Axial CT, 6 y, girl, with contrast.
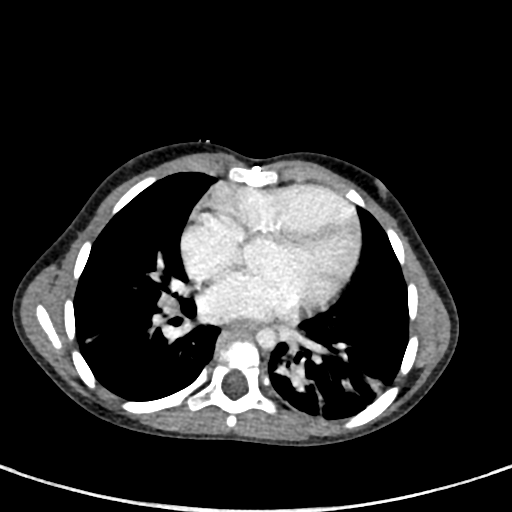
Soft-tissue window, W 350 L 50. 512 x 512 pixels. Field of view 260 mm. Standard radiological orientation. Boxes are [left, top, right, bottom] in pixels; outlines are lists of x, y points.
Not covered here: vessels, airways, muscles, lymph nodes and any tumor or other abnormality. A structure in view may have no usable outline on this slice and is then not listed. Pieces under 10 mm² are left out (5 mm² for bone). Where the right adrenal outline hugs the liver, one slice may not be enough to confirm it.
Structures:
[{"structure": "right lung", "location": ["outline 182,172 204,174 212,181 192,205 179,234 179,259 184,277 166,272 161,248 155,253 155,267 143,273 158,286 159,296 155,302 157,311 149,317 150,325 141,335 146,334 149,341 159,331 170,346 192,330 211,326 217,329 213,350 197,376 177,391 156,399 127,399 102,383 84,358 76,332 74,299 92,247 110,221 141,192 159,180 with a hole 102,329 103,333 96,340 90,344 83,342", "[181, 300, 195, 316]"], "area": "48.8 cm²"},
{"structure": "heart", "location": ["outline 302,183 317,184 331,190 344,198 355,211 360,245 355,266 344,286 319,309 292,319 225,315 209,308 192,285 181,255 182,234 197,205 223,185 274,188"], "area": "52.4 cm²"},
{"structure": "spinal canal", "location": ["[222, 370, 247, 398]"]},
{"structure": "esophagus", "location": ["[232, 319, 262, 331]"]},
{"structure": "left lung", "location": ["[290, 393, 317, 413]", "outline 361,211 368,212 381,227 397,259 407,292 407,342 399,367 389,383 369,375 360,367 357,369 356,379 372,394 367,401 352,384 351,375 343,374 336,366 343,391 360,398 363,407 351,415 328,417 325,408 330,406 316,380 307,375 307,364 321,366 326,359 333,359 352,366 347,350 353,346 344,341 325,345 317,341 304,324 336,306 352,290 356,275 361,270 364,274 368,271 367,261 363,266 365,240"], "area": "28.0 cm²"},
{"structure": "left nipple region", "location": ["[374, 178, 387, 201]"]},
{"structure": "bones", "location": ["outline 39,307 43,308 47,313 60,343 57,347 53,344 38,319 37,309", "[64, 302, 74, 337]", "[73, 353, 93, 386]", "[74, 244, 89, 275]", "outline 149,178 151,179 151,182 147,186 137,193 122,207 119,209 115,209 116,204 131,188 143,180", "outline 203,372 205,373 205,379 179,403 175,405 146,413 135,413 129,411 125,407 125,405 130,402 148,402 158,400 174,394 192,384", "outline 236,342 246,342 256,350 257,386 260,393 272,404 273,410 265,411 258,408 250,408 241,412 231,413 212,403 198,409 192,409 189,405 189,399 210,384 214,371 218,367 226,367 229,364 224,353 with a hole 229,367 240,369 248,381 248,392 237,400 231,400 221,390 221,380", "[230, 166, 275, 186]", "[347, 191, 362, 204]", "outline 391,389 395,389 396,394 383,411 365,423 356,426 348,425 352,419 372,404 380,396", "[388, 231, 403, 260]", "[402, 339, 417, 372]", "[408, 285, 417, 317]"]},
{"structure": "skin surface", "location": ["outline 191,141 218,144 254,157 295,152 332,156 365,170 392,193 443,277 455,305 458,324 455,348 446,367 408,412 370,433 323,445 285,446 164,437 126,429 92,414 71,399 32,358 20,340 13,320 16,290 29,268 68,226 100,183 118,167 149,150"]}]